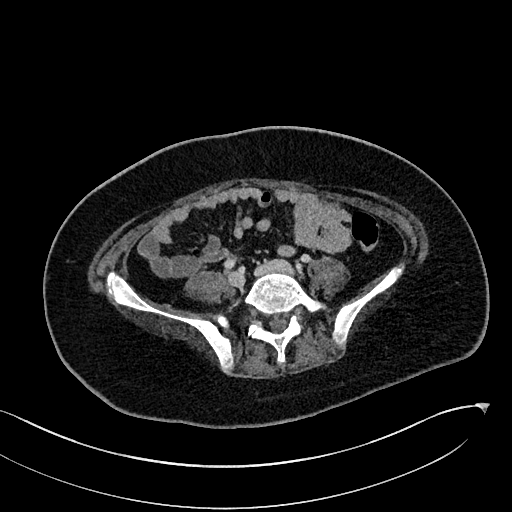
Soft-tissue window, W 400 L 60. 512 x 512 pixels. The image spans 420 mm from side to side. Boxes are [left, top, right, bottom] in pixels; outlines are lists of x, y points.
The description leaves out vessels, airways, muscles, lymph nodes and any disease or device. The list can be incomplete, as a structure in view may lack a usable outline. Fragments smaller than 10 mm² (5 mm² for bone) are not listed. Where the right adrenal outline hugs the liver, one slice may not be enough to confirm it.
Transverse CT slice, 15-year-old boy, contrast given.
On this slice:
- Small intestine: outline 248,187 304,190 338,204 350,213 350,220 342,223 349,228 352,244 340,253 299,245 292,257 279,255 277,250 282,244 296,245 294,204 274,198 269,205 259,206 254,198 248,197 238,198 236,203 229,200 217,203 214,208 193,208 184,221 169,226 173,242 158,245 164,256 198,255 207,243 209,232 229,250 226,257 205,262 194,274 181,278 158,277 148,261 137,253 136,246 147,232 177,208 224,190; outline 248,204 251,208 253,218 255,221 264,217 269,217 271,219 271,224 266,231 261,231 255,228 247,227 243,230 242,237 236,239 233,236 235,222 235,206 241,206 245,209
- Large intestine: outline 354,210 369,213 377,220 379,224 379,234 376,243 370,252 364,252 360,248 359,243 351,234 351,219
- Skeleton: outline 111,273 122,279 134,293 149,306 173,316 205,320 214,325 218,332 229,342 230,353 233,357 233,364 231,368 225,370 222,367 216,352 205,336 195,326 186,321 170,317 162,313 138,309 117,302 114,293 109,291 112,286 110,284 108,285 107,280; [218, 317, 226, 326]; outline 268,274 283,274 289,276 299,285 308,297 320,306 312,311 304,304 298,303 286,311 273,310 269,313 248,303 245,299 253,285 258,279; outline 293,316 295,316 296,321 300,326 300,330 298,333 292,336 285,345 283,351 283,361 278,360 278,351 272,344 262,339 252,337 250,334 248,334 249,328 253,324 260,327 264,331 272,334 281,334 288,327 290,319; outline 398,269 400,271 397,274 395,280 389,286 379,291 367,300 359,309 347,330 345,342 339,343 335,339 334,331 336,317 340,310 344,306 351,304 362,298 369,293 392,270
- Outer skin contour: outline 263,126 303,126 352,136 397,154 430,176 463,214 485,267 489,315 481,342 463,359 310,417 286,423 217,429 144,419 118,411 68,370 56,351 46,322 44,270 58,230 89,192 150,154 193,138